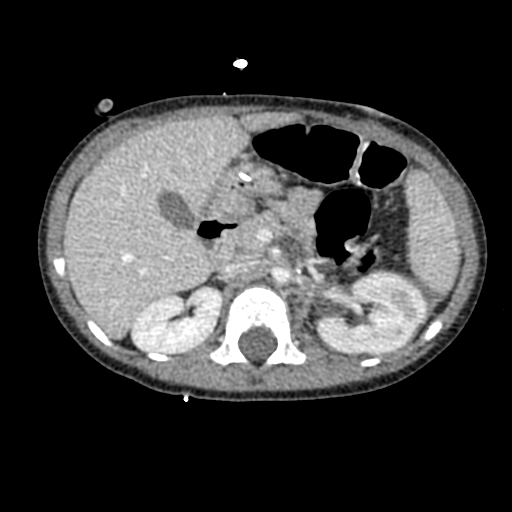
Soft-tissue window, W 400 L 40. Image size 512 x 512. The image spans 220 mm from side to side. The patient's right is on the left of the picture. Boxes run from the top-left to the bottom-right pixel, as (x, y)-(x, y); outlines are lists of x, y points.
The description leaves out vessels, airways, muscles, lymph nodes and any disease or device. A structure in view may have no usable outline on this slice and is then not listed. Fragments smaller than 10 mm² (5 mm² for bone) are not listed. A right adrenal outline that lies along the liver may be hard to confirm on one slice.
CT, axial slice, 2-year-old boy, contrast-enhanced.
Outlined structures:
Spinal canal: outline (253, 325) (265, 326) (269, 328) (275, 336) (276, 342) (273, 351) (268, 356) (262, 359) (251, 359) (247, 357) (240, 348) (239, 341) (242, 333) (248, 327). The liver is at outline (261, 111) (289, 111) (303, 117) (251, 130) (246, 145) (217, 176) (199, 215) (187, 196) (178, 189) (164, 187) (154, 197) (154, 206) (161, 220) (176, 233) (195, 238) (211, 266) (211, 274) (198, 285) (149, 299) (137, 311) (124, 336) (114, 339) (76, 299) (66, 265) (64, 231) (72, 198) (83, 177) (109, 148) (138, 132) (177, 120) (216, 115) (238, 118) (244, 113). The gallbladder is at outline (166, 189) (174, 190) (181, 194) (193, 208) (196, 216) (196, 224) (191, 234) (185, 235) (176, 231) (161, 217) (156, 205) (156, 198) (161, 191). Spleen at outline (411, 165) (418, 166) (434, 180) (451, 211) (457, 231) (460, 268) (450, 291) (440, 299) (433, 297) (422, 287) (408, 260) (410, 208) (404, 184). Stomach at outline (247, 159) (258, 160) (270, 167) (280, 182) (283, 192) (280, 195) (261, 196) (255, 203) (255, 209) (240, 218) (226, 218) (208, 213) (206, 211) (208, 203) (221, 179) (235, 165). Pancreas: outline (268, 209) (285, 224) (286, 231) (280, 234) (266, 227) (258, 228) (254, 232) (253, 236) (259, 243) (259, 252) (251, 257) (241, 259) (236, 258) (233, 249) (233, 238) (235, 234) (251, 218) (258, 213). The duodenum is at outline (204, 214) (221, 219) (243, 221) (231, 237) (232, 260) (219, 269) (214, 267) (208, 254) (203, 249) (195, 235) (198, 221). The small intestine is at outline (290, 185) (303, 185) (310, 189) (318, 188) (323, 191) (310, 213) (313, 233) (312, 256) (307, 256) (302, 253) (300, 245) (290, 236) (288, 225) (283, 219) (271, 208) (261, 207) (259, 205) (260, 199) (264, 197) (283, 196) (286, 187). The large intestine is at outline (304, 121) (326, 122) (355, 130) (368, 138) (392, 144) (409, 157) (401, 182) (392, 189) (376, 193) (377, 206) (371, 230) (379, 236) (380, 260) (376, 268) (356, 277) (336, 273) (325, 266) (315, 253) (312, 213) (323, 195) (332, 188) (315, 185) (282, 171) (256, 157) (249, 147) (249, 141) (256, 132). The right kidney is at outline (202, 286) (214, 288) (222, 296) (217, 320) (205, 340) (177, 354) (141, 350) (135, 345) (130, 334) (131, 327) (147, 304) (166, 295) (175, 295) (187, 300). Left kidney at outline (376, 271) (397, 274) (419, 290) (427, 307) (424, 318) (406, 344) (393, 352) (375, 355) (334, 351) (321, 340) (316, 329) (317, 321) (323, 316) (339, 316) (351, 326) (364, 324) (371, 327) (373, 322) (368, 316) (373, 304) (356, 300) (351, 288) (356, 280). Bones: (54, 258)-(64, 274); (88, 321)-(110, 345); (149, 352)-(167, 360); outline (254, 287) (268, 289) (284, 303) (290, 340) (295, 348) (305, 355) (301, 363) (282, 361) (269, 364) (267, 362) (276, 350) (278, 340) (273, 331) (264, 323) (252, 324) (239, 335) (237, 346) (245, 359) (244, 362) (222, 364) (210, 356) (223, 343) (230, 308) (234, 300) (247, 289); (364, 360)-(377, 365); (425, 321)-(441, 339). Skin surface at outline (196, 94) (269, 94) (358, 104) (409, 124) (442, 151) (469, 188) (480, 212) (486, 239) (486, 266) (479, 296) (466, 323) (445, 349) (411, 375) (365, 393) (295, 401) (220, 401) (183, 397) (146, 387) (108, 369) (72, 338) (49, 302) (38, 260) (40, 217) (57, 170) (88, 133) (107, 124) (114, 115) (152, 101).